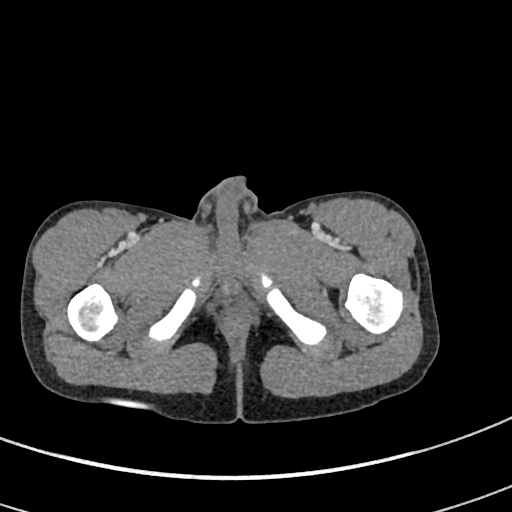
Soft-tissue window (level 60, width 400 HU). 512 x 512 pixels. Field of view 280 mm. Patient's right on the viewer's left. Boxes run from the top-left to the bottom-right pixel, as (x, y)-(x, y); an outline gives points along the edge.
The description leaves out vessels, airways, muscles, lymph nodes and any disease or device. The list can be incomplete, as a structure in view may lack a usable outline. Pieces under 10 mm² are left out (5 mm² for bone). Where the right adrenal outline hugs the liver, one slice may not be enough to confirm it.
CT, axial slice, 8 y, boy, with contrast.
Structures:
| Label | Position |
|---|---|
| Right proximal femur | (67, 284)-(117, 341) |
| Left proximal femur | outline (359, 273) (383, 279) (402, 294) (401, 313) (394, 324) (383, 332) (374, 333) (366, 329) (352, 316) (344, 305) (350, 281) (354, 275) |
| Other bones | outline (186, 290) (192, 291) (195, 296) (195, 299) (191, 309) (185, 318) (170, 337) (162, 340) (157, 340) (153, 338) (150, 335) (150, 330) (153, 325) (169, 313) (180, 296); (194, 280)-(198, 284); (262, 276)-(270, 286); outline (274, 289) (279, 291) (296, 312) (306, 318) (317, 322) (325, 329) (325, 333) (319, 341) (316, 343) (305, 343) (277, 314) (268, 301) (268, 295) |
| Skin surface | outline (228, 178) (242, 180) (259, 202) (271, 210) (313, 196) (357, 190) (384, 196) (409, 215) (425, 247) (439, 328) (439, 344) (433, 362) (412, 389) (370, 407) (324, 419) (203, 425) (173, 419) (126, 399) (90, 403) (71, 395) (58, 395) (37, 379) (22, 344) (20, 294) (26, 255) (39, 226) (55, 210) (82, 200) (124, 202) (185, 215) (209, 190) |